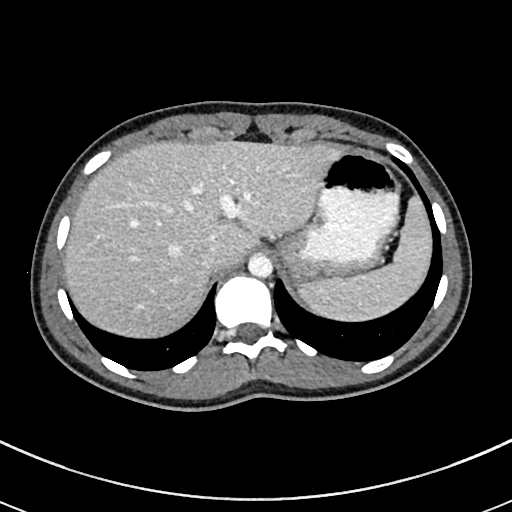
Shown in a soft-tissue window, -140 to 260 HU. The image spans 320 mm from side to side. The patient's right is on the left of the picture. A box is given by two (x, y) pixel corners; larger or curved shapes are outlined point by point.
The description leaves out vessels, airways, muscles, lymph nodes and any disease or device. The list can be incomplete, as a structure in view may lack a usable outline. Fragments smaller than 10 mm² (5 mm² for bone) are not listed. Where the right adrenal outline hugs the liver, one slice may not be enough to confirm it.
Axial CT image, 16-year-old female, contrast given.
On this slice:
Liver: outline (164, 141) (194, 146) (224, 141) (319, 145) (343, 153) (324, 169) (308, 220) (286, 235) (264, 234) (239, 264) (215, 267) (201, 302) (183, 325) (160, 337) (120, 335) (93, 324) (72, 299) (66, 274) (70, 226) (84, 191) (99, 171) (131, 150). Right lung: outline (212, 291) (215, 323) (211, 336) (192, 355) (161, 369) (135, 369) (107, 357) (94, 346) (75, 317) (77, 313) (89, 325) (114, 336) (132, 340) (159, 340) (187, 325) (200, 311). Spinal canal: outline (243, 323) (256, 324) (264, 333) (252, 344) (236, 341) (237, 328) (240, 324). Left lung: outline (433, 224) (441, 249) (441, 275) (433, 301) (409, 338) (390, 353) (363, 360) (334, 357) (293, 335) (282, 322) (274, 302) (277, 282) (282, 284) (300, 308) (334, 322) (368, 322) (397, 310) (417, 293) (426, 280) (434, 251); outline (401, 165) (410, 171) (421, 193) (409, 175) (401, 167). The stomach is at outline (347, 152) (379, 160) (396, 178) (400, 185) (397, 224) (385, 240) (379, 263) (372, 269) (352, 275) (295, 281) (284, 267) (276, 244) (312, 217) (326, 168). Spleen: outline (413, 195) (417, 195) (423, 204) (431, 234) (429, 265) (418, 290) (390, 312) (373, 319) (344, 321) (311, 310) (296, 292) (299, 284) (356, 276) (393, 261) (408, 200). The bones are at outline (65, 216) (69, 220) (69, 228) (65, 241) (63, 245) (59, 248) (57, 246) (57, 232) (59, 224); (57, 289)-(72, 319); outline (108, 151) (110, 153) (108, 158) (100, 166) (89, 173) (84, 172) (86, 164) (94, 156) (99, 153); outline (102, 358) (107, 358) (123, 366) (134, 377) (130, 378) (113, 372) (105, 366) (101, 360); (173, 357)-(196, 373); outline (237, 276) (254, 278) (267, 288) (271, 304) (271, 317) (268, 326) (246, 321) (229, 328) (219, 320) (215, 305) (218, 292) (225, 283); outline (269, 332) (271, 332) (275, 338) (286, 345) (282, 351) (273, 346) (264, 346) (260, 349) (257, 355) (252, 358) (238, 351) (230, 353) (225, 353) (223, 351) (223, 349) (230, 342) (241, 342) (248, 345) (253, 345) (261, 337) (266, 336); (296, 340)-(316, 356); outline (388, 356) (391, 356) (393, 359) (391, 363) (382, 370) (373, 373) (366, 373) (362, 371) (362, 368) (366, 364); outline (390, 143) (399, 145) (404, 148) (410, 154) (412, 159) (411, 161) (407, 163) (392, 154) (386, 146); outline (434, 203) (436, 203) (441, 208) (444, 215) (446, 230) (443, 233) (439, 229) (434, 217) (432, 209) (432, 205); (434, 275)-(447, 307). Skin surface: outline (211, 100) (307, 102) (355, 110) (391, 124) (422, 152) (457, 206) (471, 256) (471, 289) (463, 319) (450, 341) (430, 361) (396, 383) (351, 397) (322, 401) (260, 397) (220, 409) (176, 411) (132, 401) (101, 389) (70, 370) (50, 350) (34, 318) (30, 272) (42, 219) (64, 175) (95, 140) (118, 124) (153, 110).